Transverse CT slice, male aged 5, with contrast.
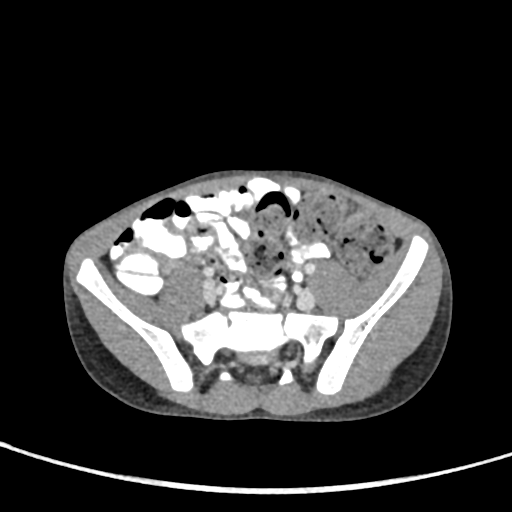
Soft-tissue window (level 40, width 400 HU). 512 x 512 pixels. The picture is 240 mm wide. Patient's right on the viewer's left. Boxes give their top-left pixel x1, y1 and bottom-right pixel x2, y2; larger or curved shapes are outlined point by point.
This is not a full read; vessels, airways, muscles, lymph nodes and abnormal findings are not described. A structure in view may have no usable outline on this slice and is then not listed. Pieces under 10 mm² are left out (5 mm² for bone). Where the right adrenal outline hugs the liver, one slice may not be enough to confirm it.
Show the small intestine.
Outline [256, 176, 266, 176, 279, 184, 299, 188, 300, 196, 294, 204, 282, 189, 269, 189, 253, 205, 248, 215, 250, 232, 240, 248, 249, 271, 257, 277, 276, 277, 286, 271, 291, 246, 286, 233, 290, 226, 298, 243, 323, 243, 330, 254, 327, 258, 310, 259, 304, 264, 304, 282, 291, 284, 276, 311, 249, 305, 238, 308, 220, 305, 220, 290, 215, 279, 217, 273, 196, 255, 173, 259, 162, 266, 158, 274, 120, 268, 136, 239, 134, 220, 149, 205, 164, 197, 220, 192].
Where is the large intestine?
Outline [128, 226, 131, 226, 134, 230, 134, 239, 119, 263, 119, 270, 121, 272, 159, 276, 162, 279, 162, 286, 159, 291, 153, 295, 138, 293, 121, 283, 116, 277, 114, 268, 110, 261, 110, 244, 115, 237]; outline [272, 190, 282, 191, 294, 206, 300, 201, 302, 190, 321, 191, 358, 202, 393, 234, 393, 256, 368, 277, 360, 277, 349, 271, 323, 241, 298, 241, 290, 224, 285, 230, 289, 248, 284, 271, 273, 276, 254, 274, 241, 249, 252, 232, 249, 223, 252, 209, 265, 192].
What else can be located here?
Bones: outline [87, 258, 92, 261, 112, 294, 128, 310, 141, 320, 166, 331, 170, 335, 191, 372, 192, 386, 189, 390, 178, 391, 174, 389, 151, 346, 128, 323, 77, 280, 76, 277, 82, 262]; outline [232, 311, 280, 314, 282, 326, 289, 313, 335, 317, 337, 328, 323, 341, 319, 353, 309, 362, 304, 360, 304, 345, 297, 339, 288, 338, 270, 350, 239, 351, 222, 346, 214, 352, 208, 364, 203, 363, 194, 352, 193, 345, 183, 336, 182, 326, 218, 312, 227, 319, 229, 327, 232, 322, 228, 314]; x1=279 y1=369 x2=292 y2=384; outline [414, 236, 422, 238, 428, 247, 411, 283, 372, 326, 354, 356, 340, 389, 332, 394, 320, 392, 317, 388, 318, 376, 338, 338, 343, 333, 345, 321, 368, 310, 389, 287, 406, 257]
Skin surface: outline [234, 169, 294, 170, 324, 176, 409, 213, 434, 234, 445, 255, 451, 278, 451, 322, 439, 363, 423, 387, 409, 400, 385, 413, 350, 421, 216, 420, 169, 416, 137, 409, 108, 393, 89, 375, 74, 348, 64, 306, 64, 263, 73, 242, 88, 228, 127, 206, 158, 196, 196, 176]